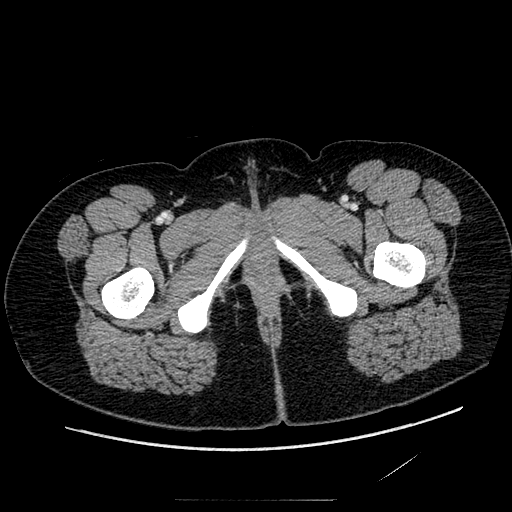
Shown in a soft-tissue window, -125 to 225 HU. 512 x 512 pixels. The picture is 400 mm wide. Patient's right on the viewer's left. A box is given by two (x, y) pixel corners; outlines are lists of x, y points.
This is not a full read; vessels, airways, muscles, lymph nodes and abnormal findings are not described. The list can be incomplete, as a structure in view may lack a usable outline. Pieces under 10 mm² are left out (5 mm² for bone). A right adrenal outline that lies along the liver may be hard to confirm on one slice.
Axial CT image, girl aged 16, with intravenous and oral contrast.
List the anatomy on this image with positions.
| Organ or tissue | Where |
|---|---|
| Right proximal femur | (102, 267)-(154, 318) |
| Rectum | (259, 287)-(278, 308) |
| Left proximal femur | (373, 242)-(425, 286) |
| Other bones | outline (244, 241) (243, 252) (214, 290) (206, 313) (206, 324) (196, 332) (189, 332) (184, 329) (178, 318) (178, 310) (180, 307) (202, 294) (207, 289) (225, 259) (238, 245); outline (277, 241) (294, 249) (327, 280) (351, 288) (356, 293) (357, 298) (354, 311) (348, 315) (341, 316) (333, 313) (326, 296) (313, 278) (283, 254) (277, 245) |
| Skin surface | outline (252, 138) (285, 140) (311, 154) (344, 140) (406, 142) (432, 150) (465, 169) (492, 199) (511, 240) (509, 296) (486, 363) (476, 372) (439, 391) (369, 417) (313, 427) (274, 425) (257, 431) (179, 431) (133, 423) (74, 403) (36, 381) (16, 344) (3, 292) (16, 247) (40, 210) (65, 186) (95, 172) (143, 162) (183, 166) (210, 148) |